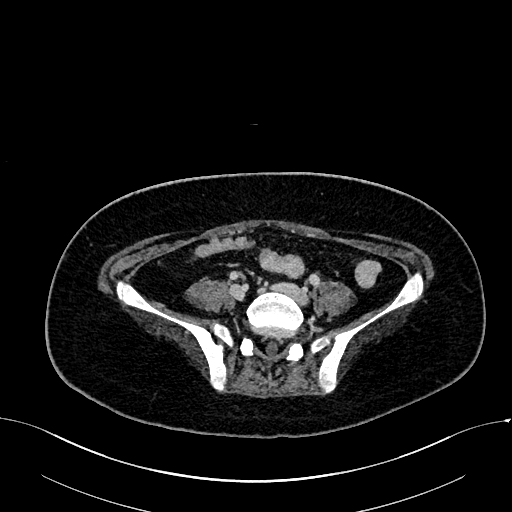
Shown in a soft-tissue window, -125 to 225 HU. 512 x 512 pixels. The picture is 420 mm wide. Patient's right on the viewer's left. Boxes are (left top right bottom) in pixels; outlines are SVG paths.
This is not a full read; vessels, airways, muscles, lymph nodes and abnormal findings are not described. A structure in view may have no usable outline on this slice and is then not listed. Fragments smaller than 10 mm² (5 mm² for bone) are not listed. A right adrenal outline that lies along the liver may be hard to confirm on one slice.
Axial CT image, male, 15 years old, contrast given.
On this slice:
[{"structure": "large intestine", "location": ["outline M223 236H246L255 240L256 244L254 247L248 249H231L201 258L196 256L194 251L197 246L206 243L211 238Z", "outline M265 247L272 249L280 255L294 253L301 256L305 267L303 275L297 279H291L285 273H273L265 270L260 265L258 257L259 251Z", "outline M364 259L375 260L379 262L382 266L381 271L377 274L374 286L368 289L361 288L354 278V269L357 263Z"]},
{"structure": "bones", "location": ["outline M120 282L125 286H130L149 305L159 312L177 320L199 326L209 333L212 341L222 348V362L225 367L224 379L221 383L223 386L222 388L219 389L214 386L208 361L196 337L187 328L175 321L152 311L126 303L118 295L117 287Z", "outline M216 324L227 330L229 337L231 339V345L228 344L215 332L214 327Z", "outline M244 338L250 340L252 343L251 355L243 354L240 349V346Z", "outline M273 292L283 294L292 299L299 308L303 318L295 329L292 330L277 326L256 327L250 322L246 312L253 301L262 294Z", "outline M295 343L301 346L302 355L296 360H290L287 358L289 355V349Z", "(312 337 327 351)", "outline M417 274L422 281L421 292L412 301L379 315L359 329L349 339L337 365L334 386L328 391L325 390L319 382L320 368L324 358L331 351L334 345L335 337L342 332L356 328L381 313L395 300L407 282Z"]},
{"structure": "skin surface", "location": ["outline M242 172H321L359 178L404 192L444 216L471 251L483 288L485 330L481 347L470 368L450 385L362 425L307 437L269 439L198 435L134 421L98 405L65 383L50 360L44 323L56 267L78 229L101 208L132 192L177 180Z"]}]